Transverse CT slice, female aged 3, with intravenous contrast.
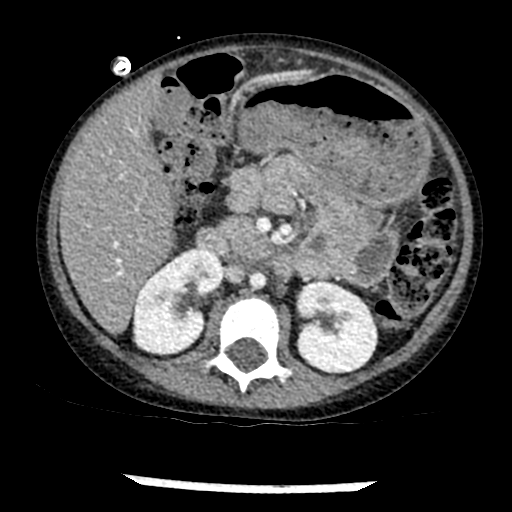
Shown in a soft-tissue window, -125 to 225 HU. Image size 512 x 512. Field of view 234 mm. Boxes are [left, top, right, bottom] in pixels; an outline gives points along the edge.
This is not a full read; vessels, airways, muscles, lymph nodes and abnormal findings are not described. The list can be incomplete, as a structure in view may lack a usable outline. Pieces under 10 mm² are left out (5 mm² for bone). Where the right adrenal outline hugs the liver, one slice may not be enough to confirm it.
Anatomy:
[{"structure": "liver", "location": ["outline 147,78 153,79 148,106 148,136 155,165 172,205 174,244 169,254 137,288 124,330 112,335 91,315 70,279 59,241 59,208 69,165 89,127 118,97"], "area": "39.8 cm²"},
{"structure": "right kidney", "location": ["outline 191,248 202,248 213,253 222,267 222,280 215,288 201,297 197,286 189,282 187,291 177,302 179,313 189,306 201,313 202,331 191,345 177,353 153,355 144,352 137,347 133,333 138,293 156,271"], "area": "12.8 cm²"},
{"structure": "small intestine", "location": ["outline 216,51 233,52 244,61 245,71 238,86 232,92 213,93 190,101 174,131 167,134 156,132 150,125 149,114 157,78 184,60", "outline 286,152 346,195 383,212 382,229 396,228 399,231 397,249 379,283 360,288 332,278 302,278 297,273 300,235 288,216 262,209 254,213 232,212 224,207 222,201 230,190 224,178 231,171 252,163 264,166"], "area": "35.1 cm²"},
{"structure": "large intestine", "location": ["outline 220,93 227,96 234,141 216,148 213,175 218,185 215,193 195,228 187,234 179,234 174,221 174,203 156,162 155,146 159,140 180,128 193,102", "outline 440,173 448,174 455,184 453,202 459,221 455,252 435,295 422,314 405,329 385,332 374,315 372,302 388,292 386,274 404,233 416,218 425,215 418,200 420,186"], "area": "29.1 cm²"},
{"structure": "duodenum", "location": ["outline 203,225 210,225 214,227 226,239 229,245 229,251 226,254 217,254 209,249 199,247 196,245 196,231 199,227", "outline 281,248 289,248 295,256 295,270 293,274 287,279 281,279 272,275 265,269 263,265 264,261 271,254"], "area": "3.2 cm²"},
{"structure": "pancreas", "location": ["outline 240,214 250,215 254,220 255,227 258,232 276,248 261,261 249,262 237,257 228,240 216,227 216,224 220,219 226,216"], "area": "3.7 cm²"},
{"structure": "stomach", "location": ["outline 327,70 344,70 383,86 407,103 425,124 431,141 429,167 416,189 399,203 390,207 366,204 336,186 286,147 278,146 252,154 240,146 237,116 244,94 263,84 298,80"], "area": "37.1 cm²"},
{"structure": "left kidney", "location": ["outline 313,281 337,284 357,295 369,308 377,327 378,340 372,355 360,368 345,373 331,373 315,367 300,356 297,339 304,321 296,309 296,296 305,284"], "area": "12.7 cm²"},
{"structure": "bones", "location": ["outline 252,298 265,302 273,310 278,328 275,358 278,365 290,373 285,374 283,380 277,374 270,378 255,377 242,391 239,382 234,377 209,362 221,352 220,328 228,309 241,300 with a hole 244,336 255,338 268,352 266,362 246,374 241,372 223,353 223,349 228,344"]},
{"structure": "skin surface", "location": ["outline 256,32 293,34 333,42 372,58 401,77 434,108 454,135 473,173 481,204 483,238 475,286 459,324 443,348 416,376 388,396 357,411 310,424 286,425 193,415 155,407 118,391 94,374 65,340 49,308 38,270 36,219 42,185 56,150 80,115 108,86 145,62 193,44"]}]